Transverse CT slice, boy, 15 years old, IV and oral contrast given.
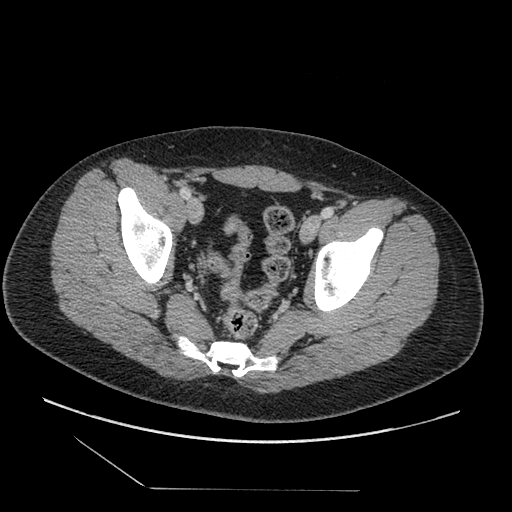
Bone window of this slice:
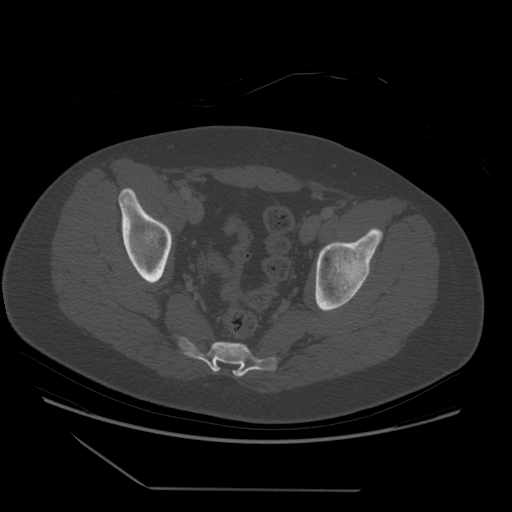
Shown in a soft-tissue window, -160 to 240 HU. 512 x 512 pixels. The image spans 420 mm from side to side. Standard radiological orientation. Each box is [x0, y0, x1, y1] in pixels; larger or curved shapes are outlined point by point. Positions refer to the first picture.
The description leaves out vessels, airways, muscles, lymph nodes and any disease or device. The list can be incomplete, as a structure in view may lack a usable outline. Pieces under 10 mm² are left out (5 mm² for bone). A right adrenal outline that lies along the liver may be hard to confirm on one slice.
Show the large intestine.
Outline 274,205 285,206 293,219 293,227 286,234 291,243 285,255 289,261 289,270 279,286 279,295 267,309 255,313 246,305 227,302 220,297 219,278 206,267 205,258 212,251 231,258 230,250 236,234 226,235 222,223 230,212 235,213 252,230 252,241 248,248 252,257 243,267 240,289 245,293 260,287 266,281 262,261 268,255 264,245 268,229 262,218 262,210.
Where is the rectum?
At [223, 306, 259, 338].
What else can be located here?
Bones: outline 126,187 134,191 140,205 148,214 169,228 172,236 172,244 164,271 154,283 147,282 136,271 123,244 118,196; outline 181,337 186,338 191,342 209,361 212,360 212,357 206,354 214,342 233,342 244,344 255,358 265,359 274,357 276,359 275,368 249,370 241,376 236,376 232,370 236,370 239,367 238,364 217,360 216,364 219,369 214,372 204,361 184,353 185,351 179,345 with a hole 247,357 255,362 252,366 244,366 244,361; outline 373,227 379,229 382,236 370,260 370,271 364,282 355,295 343,305 329,311 320,309 314,295 315,266 320,250 333,241 355,241
Skin surface: outline 206,126 267,128 329,140 389,168 445,208 467,238 481,281 483,319 479,339 470,357 436,381 381,405 317,421 261,425 185,411 127,395 74,371 25,341 8,317 1,291 1,272 20,227 41,195 74,164 104,148 155,134